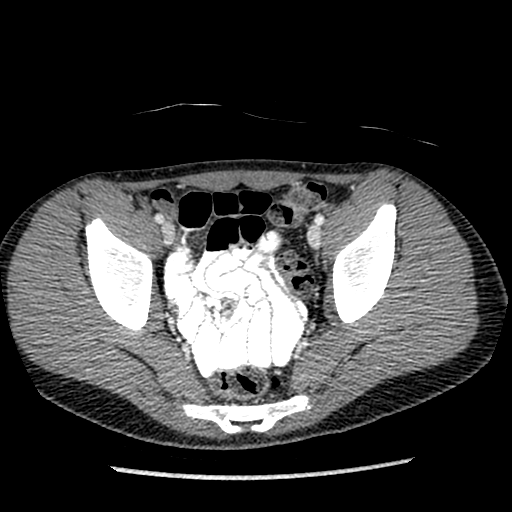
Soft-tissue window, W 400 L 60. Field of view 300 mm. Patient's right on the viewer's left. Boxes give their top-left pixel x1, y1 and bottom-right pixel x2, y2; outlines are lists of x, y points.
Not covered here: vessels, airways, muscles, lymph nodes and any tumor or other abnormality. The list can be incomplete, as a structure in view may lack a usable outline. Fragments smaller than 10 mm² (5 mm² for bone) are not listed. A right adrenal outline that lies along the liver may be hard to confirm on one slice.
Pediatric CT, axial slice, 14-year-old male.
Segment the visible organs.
| Structure | Location |
|---|---|
| Small intestine | outline [158, 187, 168, 187, 177, 195, 193, 189, 236, 192, 252, 188, 267, 191, 273, 196, 263, 214, 268, 227, 279, 238, 272, 264, 281, 282, 308, 313, 307, 324, 283, 366, 242, 363, 234, 367, 216, 367, 207, 377, 202, 376, 191, 344, 179, 330, 176, 308, 163, 287, 164, 263, 178, 242, 179, 228, 150, 203, 148, 193] |
| Rectum | outline [246, 366, 265, 371, 279, 372, 282, 377, 278, 385, 272, 391, 255, 400, 236, 400, 220, 398, 215, 395, 210, 383, 210, 376, 212, 374, 221, 370, 238, 370] |
| Large intestine | outline [308, 180, 320, 180, 329, 185, 333, 191, 326, 202, 318, 209, 304, 216, 294, 225, 281, 227, 271, 223, 267, 217, 267, 213, 271, 207, 291, 187, 301, 185]; outline [280, 246, 283, 248, 295, 250, 313, 265, 317, 275, 317, 283, 315, 289, 311, 293, 298, 295, 294, 293, 286, 284, 283, 275, 275, 263, 275, 254] |
| Bones | outline [96, 218, 117, 238, 144, 254, 151, 262, 150, 306, 146, 322, 138, 330, 127, 329, 112, 319, 95, 294, 88, 267, 86, 227]; outline [299, 395, 307, 397, 307, 404, 310, 407, 283, 416, 265, 431, 257, 431, 251, 428, 254, 425, 260, 424, 263, 421, 262, 418, 246, 421, 231, 419, 229, 422, 232, 425, 238, 426, 240, 430, 228, 433, 210, 419, 192, 418, 185, 413, 183, 407, 187, 404, 200, 406, 257, 406, 282, 402]; outline [384, 204, 391, 204, 396, 211, 394, 255, 382, 294, 384, 297, 352, 324, 346, 323, 339, 316, 333, 297, 333, 266, 340, 251, 367, 228, 377, 210] |
| Skin surface | outline [243, 158, 388, 164, 413, 174, 443, 195, 476, 229, 491, 253, 507, 291, 501, 326, 485, 364, 454, 388, 367, 425, 246, 451, 187, 450, 139, 441, 95, 425, 49, 401, 37, 388, 25, 366, 1, 298, 1, 235, 38, 198, 84, 174] |